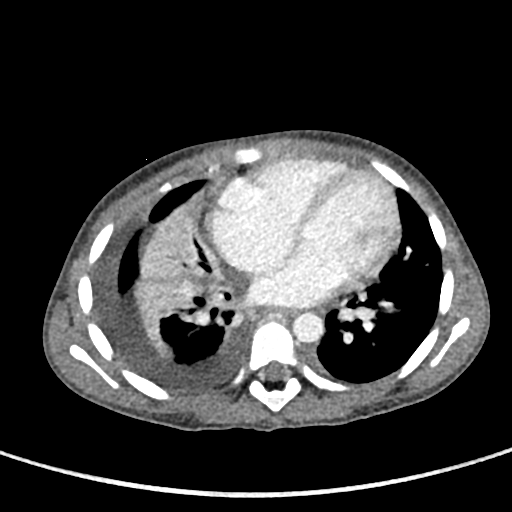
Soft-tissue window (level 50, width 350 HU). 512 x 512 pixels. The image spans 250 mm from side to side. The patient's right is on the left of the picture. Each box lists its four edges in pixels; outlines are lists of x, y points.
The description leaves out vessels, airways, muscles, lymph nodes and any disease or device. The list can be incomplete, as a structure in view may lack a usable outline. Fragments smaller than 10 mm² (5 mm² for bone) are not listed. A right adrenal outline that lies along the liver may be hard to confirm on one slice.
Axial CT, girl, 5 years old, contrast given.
On this slice:
Right lung: outline (132, 241) (135, 243) (135, 275) (128, 286) (122, 288) (120, 285) (120, 267) (124, 255); outline (191, 183) (199, 183) (200, 185) (191, 194) (174, 206) (160, 219) (152, 219) (152, 211) (164, 197) (173, 190); outline (171, 318) (176, 318) (184, 324) (189, 324) (192, 326) (185, 335) (188, 339) (193, 334) (203, 334) (213, 326) (221, 329) (221, 339) (215, 348) (203, 357) (182, 359) (180, 356) (183, 350) (181, 349) (177, 351) (175, 344) (172, 341) (167, 341) (162, 332) (163, 322)
Heart: outline (287, 159) (338, 162) (364, 168) (383, 178) (395, 196) (399, 241) (380, 271) (360, 289) (315, 306) (249, 306) (243, 303) (243, 299) (250, 280) (244, 273) (230, 267) (217, 253) (208, 235) (206, 217) (226, 183) (254, 169)
Esophagus: left=265, top=306, right=288, bottom=317
Vertebral canal: left=267, top=362, right=283, bottom=380
Left lung: outline (400, 191) (427, 219) (439, 251) (441, 282) (435, 316) (419, 344) (392, 371) (369, 381) (337, 377) (318, 354) (328, 333) (327, 316) (334, 315) (337, 323) (335, 333) (340, 335) (345, 346) (349, 346) (354, 342) (355, 329) (360, 328) (371, 336) (380, 315) (395, 317) (406, 308) (387, 299) (385, 289) (373, 298) (369, 294) (374, 286) (383, 283) (382, 273) (401, 251) (402, 262) (406, 262) (414, 252) (409, 243) (403, 244) (404, 226) (398, 202)
Bone: outline (72, 345) (76, 345) (81, 348) (117, 384) (117, 387) (113, 387) (90, 365) (80, 359) (75, 358) (70, 353) (70, 347); outline (84, 276) (86, 276) (90, 282) (92, 295) (91, 306) (86, 313) (80, 305) (78, 296) (78, 286) (81, 278); outline (89, 324) (95, 325) (107, 340) (112, 351) (109, 359) (105, 358) (94, 345) (89, 334); outline (109, 224) (111, 224) (112, 226) (112, 231) (109, 238) (100, 254) (95, 260) (90, 262) (89, 255) (91, 247) (99, 233); outline (124, 370) (134, 373) (150, 381) (163, 390) (166, 393) (167, 397) (164, 399) (158, 399) (140, 391) (127, 380) (123, 374); left=237, top=149, right=259, bottom=162; outline (270, 322) (275, 322) (283, 326) (289, 333) (292, 340) (292, 356) (296, 362) (294, 364) (283, 363) (276, 359) (272, 359) (256, 369) (252, 369) (250, 367) (250, 361) (254, 335) (259, 328); outline (291, 378) (295, 378) (297, 380) (300, 388) (293, 397) (276, 411) (271, 409) (265, 403) (258, 399) (250, 391) (250, 385) (254, 381) (259, 382) (267, 392) (271, 392) (274, 390) (283, 391) (286, 387) (288, 380); left=303, top=366, right=344, bottom=390; left=372, top=162, right=408, bottom=189; outline (435, 329) (437, 330) (437, 336) (431, 349) (415, 368) (406, 375) (400, 377) (399, 375) (403, 367) (411, 356) (428, 335); left=429, top=214, right=445, bottom=247; outline (463, 318) (467, 318) (469, 320) (467, 329) (449, 345) (440, 360) (435, 365) (432, 366) (432, 360) (440, 352) (450, 337) (452, 328); outline (448, 271) (451, 272) (453, 278) (453, 291) (450, 305) (448, 309) (443, 313) (440, 310) (440, 294) (444, 277)
Body surface (skin): outline (296, 129) (342, 132) (380, 144) (411, 163) (438, 192) (477, 264) (489, 303) (487, 334) (466, 369) (436, 394) (407, 407) (344, 425) (281, 431) (175, 429) (111, 411) (70, 389) (48, 362) (43, 346) (43, 322) (68, 251) (94, 206) (128, 175) (181, 148) (226, 138)